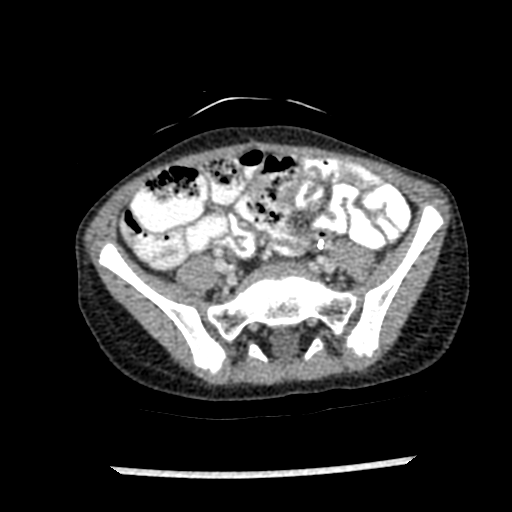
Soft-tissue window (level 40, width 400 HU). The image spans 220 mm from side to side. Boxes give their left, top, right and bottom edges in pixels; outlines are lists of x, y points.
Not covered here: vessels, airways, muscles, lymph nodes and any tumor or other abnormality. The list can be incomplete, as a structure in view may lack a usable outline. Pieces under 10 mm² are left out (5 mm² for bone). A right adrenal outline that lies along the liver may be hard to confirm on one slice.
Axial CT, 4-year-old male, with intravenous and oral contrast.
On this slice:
- Small intestine: outline (126, 204) (143, 229) (151, 235) (182, 230) (199, 221) (213, 207) (227, 208) (242, 228) (253, 232) (254, 252) (249, 257) (242, 257) (224, 243) (215, 243) (193, 253) (173, 269) (152, 269) (133, 253) (118, 231) (118, 220); left=261, top=240, right=306, bottom=260; outline (318, 155) (351, 160) (389, 181) (403, 195) (409, 208) (410, 220) (404, 234) (397, 241) (375, 250) (332, 229) (297, 227) (293, 222) (297, 210) (292, 196) (302, 184) (304, 160)
- Large intestine: outline (250, 144) (284, 150) (299, 157) (297, 183) (283, 200) (283, 204) (294, 212) (289, 224) (297, 230) (327, 232) (334, 238) (319, 239) (312, 246) (279, 241) (248, 223) (232, 208) (220, 204) (209, 205) (197, 219) (186, 225) (160, 232) (145, 228) (132, 207) (131, 196) (150, 173) (167, 164) (202, 160)
- Bones: outline (108, 243) (114, 246) (126, 264) (146, 285) (165, 298) (191, 306) (196, 310) (203, 328) (221, 347) (225, 355) (221, 366) (215, 372) (213, 373) (209, 368) (195, 364) (193, 354) (183, 334) (158, 305) (99, 262) (101, 251); outline (290, 276) (303, 277) (332, 291) (349, 293) (356, 298) (355, 307) (339, 333) (321, 318) (310, 316) (288, 324) (249, 322) (228, 340) (208, 318) (207, 311) (211, 306) (230, 302) (252, 284) (264, 279) (280, 280); left=249, top=344, right=266, bottom=361; left=305, top=339, right=321, bottom=359; outline (426, 206) (431, 206) (439, 214) (442, 223) (431, 235) (402, 278) (383, 316) (377, 347) (369, 356) (365, 353) (359, 355) (347, 345) (347, 339) (360, 320) (365, 295) (388, 279) (402, 262) (413, 241)
- Skin surface: outline (259, 125) (292, 125) (325, 133) (425, 174) (442, 184) (452, 195) (467, 239) (469, 290) (459, 329) (448, 349) (433, 364) (415, 374) (365, 388) (257, 401) (217, 402) (177, 397) (145, 387) (120, 372) (104, 355) (83, 317) (78, 300) (75, 243) (80, 224) (88, 211) (121, 179) (177, 142) (215, 128)